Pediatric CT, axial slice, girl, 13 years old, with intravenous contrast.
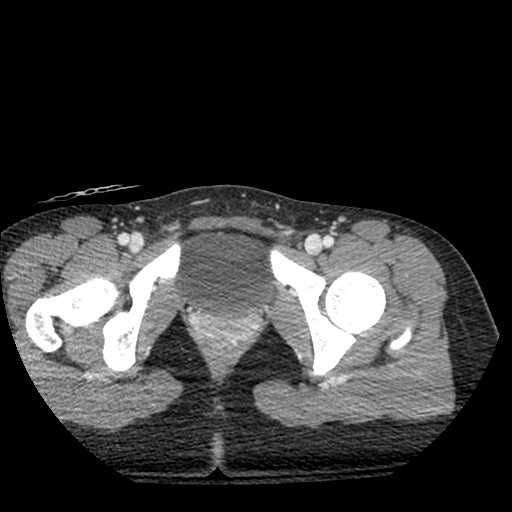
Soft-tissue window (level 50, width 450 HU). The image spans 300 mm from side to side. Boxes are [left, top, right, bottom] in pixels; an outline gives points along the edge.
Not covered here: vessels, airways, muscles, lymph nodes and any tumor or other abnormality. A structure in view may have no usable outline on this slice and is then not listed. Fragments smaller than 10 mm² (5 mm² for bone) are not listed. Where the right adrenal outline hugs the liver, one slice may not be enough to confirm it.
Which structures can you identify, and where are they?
Right proximal femur: outline 94,277 111,280 119,286 121,293 116,302 101,317 83,326 71,325 58,315 52,314 50,317 53,320 53,328 62,339 62,344 52,352 43,351 26,330 25,316 30,305 40,297 57,296; 12.8 cm². Urinary bladder at outline 208,232 238,234 268,246 273,281 271,302 258,302 244,313 223,314 193,305 183,298 176,285 181,244; 22.9 cm². The rectum is at outline 205,337 226,340 234,347 234,349 225,354 213,353 204,347 202,340; 1.4 cm². The left femoral head is at outline 350,271 374,278 380,284 385,296 385,306 379,319 371,328 360,334 353,334 341,328 329,317 325,308 325,298 331,284 339,276; outline 408,323 412,328 412,335 410,340 404,346 398,349 390,349 388,346 389,344 401,335; 11.1 cm². Other bones: outline 174,244 180,248 177,271 171,278 162,282 158,276 153,282 155,288 150,292 138,330 134,352 135,361 126,370 115,371 108,367 103,358 103,327 119,312 130,310 133,303 129,289 130,282 147,264; outline 273,250 277,250 288,259 325,280 326,283 317,302 320,313 355,338 339,361 322,375 313,373 313,342 299,298 291,293 290,291 294,289 289,284 282,284 274,275 270,257. Skin surface: outline 230,184 252,186 302,201 371,208 410,218 445,237 473,271 497,327 497,340 491,356 471,394 445,428 390,473 336,481 265,484 141,483 117,471 83,445 54,414 34,384 20,356 6,314 0,272 2,232 27,216 51,208 73,204 117,205 193,186.